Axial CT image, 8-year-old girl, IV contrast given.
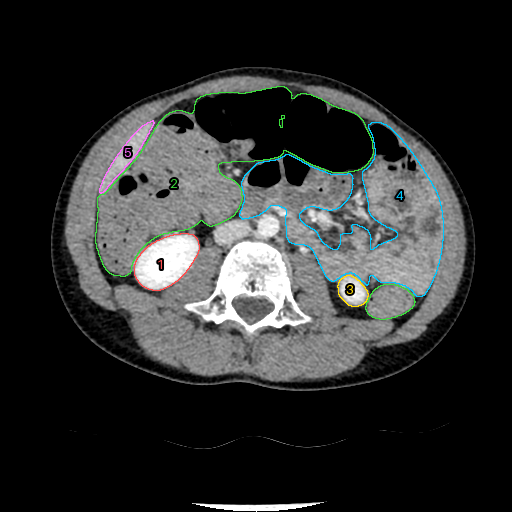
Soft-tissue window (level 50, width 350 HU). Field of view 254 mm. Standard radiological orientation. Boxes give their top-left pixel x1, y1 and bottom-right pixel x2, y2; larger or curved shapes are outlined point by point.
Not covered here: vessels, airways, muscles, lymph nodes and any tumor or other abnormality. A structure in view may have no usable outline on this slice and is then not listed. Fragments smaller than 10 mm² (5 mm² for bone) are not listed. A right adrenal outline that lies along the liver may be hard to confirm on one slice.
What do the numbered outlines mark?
1: right kidney
2: large intestine
3: left kidney
4: small intestine
5: liver
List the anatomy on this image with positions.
[{"structure": "liver", "location": ["outline [152, 120, 154, 123, 137, 153, 107, 188, 100, 193, 99, 188, 102, 180, 117, 154, 130, 137, 142, 125]"], "area": "2.7 cm²"},
{"structure": "small intestine", "location": ["outline [371, 122, 386, 124, 402, 139, 439, 197, 443, 218, 441, 254, 433, 280, 422, 296, 416, 296, 404, 285, 380, 282, 372, 275, 367, 285, 350, 272, 334, 281, 329, 280, 308, 246, 288, 241, 286, 210, 283, 207, 271, 205, 259, 215, 243, 219, 239, 216, 244, 201, 241, 186, 244, 175, 258, 162, 289, 154, 328, 173, 352, 175, 351, 193, 340, 207, 327, 210, 310, 206, 299, 214, 300, 219, 314, 229, 325, 244, 336, 249, 340, 234, 350, 233, 352, 224, 368, 230, 371, 249, 394, 238, 397, 233, 375, 220, 368, 211, 362, 171, 375, 154, 368, 128]"], "area": "43.1 cm²"},
{"structure": "large intestine", "location": ["outline [276, 86, 286, 87, 292, 98, 300, 93, 311, 94, 357, 114, 372, 140, 373, 154, 368, 163, 354, 171, 331, 172, 285, 150, 280, 156, 270, 159, 222, 162, 218, 165, 219, 171, 234, 180, 241, 189, 241, 203, 233, 216, 212, 226, 201, 220, 188, 229, 161, 234, 139, 251, 130, 273, 125, 276, 109, 273, 102, 264, 95, 243, 97, 197, 136, 158, 158, 122, 175, 110, 191, 113, 196, 99, 205, 94, 244, 93]", "x1=365 y1=284 x2=415 y2=319"], "area": "63.4 cm²"},
{"structure": "right kidney", "location": ["outline [180, 233, 193, 234, 198, 240, 199, 250, 189, 268, 177, 281, 163, 289, 152, 290, 142, 286, 134, 275, 134, 264, 137, 257, 148, 245, 156, 240]"], "area": "6.6 cm²"},
{"structure": "left kidney", "location": ["x1=337 y1=275 x2=368 y2=306"], "area": "1.8 cm²"},
{"structure": "bones", "location": ["outline [241, 242, 261, 242, 281, 255, 292, 298, 308, 320, 295, 325, 285, 323, 280, 327, 261, 326, 250, 332, 235, 320, 225, 319, 216, 323, 212, 319, 205, 319, 203, 314, 210, 314, 214, 307, 216, 315, 222, 314, 226, 309, 226, 296, 221, 290, 207, 305, 196, 305, 195, 311, 186, 307, 188, 304, 202, 302, 213, 294, 226, 257, 232, 248] with a hole [241, 293, 265, 295, 275, 307, 263, 319, 249, 326, 231, 305, 233, 297]"]},
{"structure": "skin surface", "location": ["outline [243, 67, 316, 74, 363, 92, 420, 134, 455, 176, 473, 223, 475, 254, 471, 283, 463, 307, 448, 332, 431, 351, 409, 367, 375, 381, 319, 390, 276, 389, 249, 383, 183, 383, 148, 373, 110, 355, 92, 342, 68, 313, 54, 278, 51, 231, 60, 188, 80, 149, 104, 123, 134, 102, 208, 74]"]}]